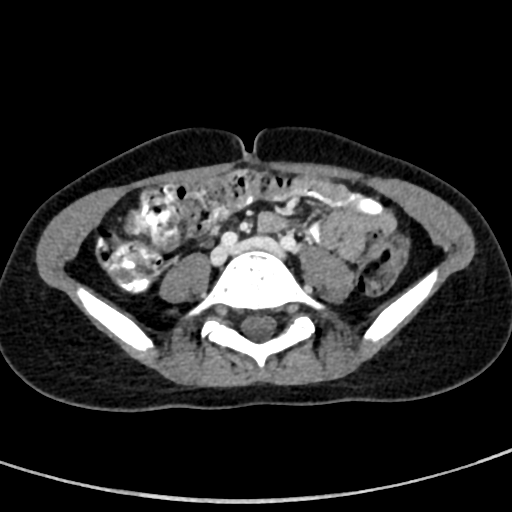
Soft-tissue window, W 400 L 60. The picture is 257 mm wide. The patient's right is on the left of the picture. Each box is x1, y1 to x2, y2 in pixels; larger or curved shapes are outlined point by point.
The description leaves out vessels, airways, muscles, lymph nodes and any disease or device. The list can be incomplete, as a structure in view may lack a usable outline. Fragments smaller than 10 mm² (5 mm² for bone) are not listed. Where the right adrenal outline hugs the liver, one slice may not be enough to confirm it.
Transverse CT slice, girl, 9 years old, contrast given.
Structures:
Small intestine: x1=229 y1=215 x2=239 y2=224; outline [264, 210, 270, 210, 284, 217, 295, 216, 297, 219, 291, 226, 286, 229, 270, 233, 260, 233, 257, 230, 257, 217, 258, 214]; outline [299, 175, 340, 182, 354, 192, 390, 207, 397, 217, 396, 229, 390, 234, 381, 226, 367, 230, 364, 234, 364, 250, 354, 263, 348, 262, 333, 251, 318, 245, 312, 238, 309, 227, 326, 211, 323, 203, 306, 195, 293, 196, 282, 201, 273, 200, 278, 195, 290, 192]. The large intestine is at outline [243, 168, 293, 176, 296, 182, 291, 190, 270, 200, 253, 202, 169, 251, 164, 256, 165, 263, 159, 275, 142, 293, 124, 290, 102, 270, 95, 254, 95, 229, 99, 225, 107, 226, 121, 238, 130, 240, 132, 237, 124, 230, 123, 223, 128, 211, 139, 206, 138, 196, 142, 190, 159, 184, 206, 180]; outline [376, 228, 381, 228, 387, 235, 395, 232, 405, 234, 410, 239, 410, 249, 405, 265, 390, 288, 380, 296, 368, 297, 356, 290, 356, 265, 359, 257, 366, 249, 366, 233]. Bones: outline [80, 288, 132, 321, 151, 341, 151, 347, 148, 347, 145, 350, 136, 349, 118, 337, 90, 314, 77, 293]; outline [250, 249, 275, 256, 300, 288, 321, 307, 315, 307, 304, 301, 289, 301, 274, 307, 254, 309, 212, 303, 197, 313, 191, 313, 210, 294, 229, 263]; outline [303, 316, 311, 321, 314, 330, 308, 337, 269, 354, 265, 358, 262, 366, 250, 355, 212, 341, 208, 333, 202, 336, 204, 324, 207, 321, 213, 320, 235, 331, 255, 344, 262, 344, 284, 334, 297, 318]; outline [434, 271, 436, 272, 436, 279, 428, 294, 400, 322, 384, 336, 375, 341, 364, 336, 378, 316, 387, 307]. The skin surface is at outline [279, 125, 329, 130, 405, 160, 453, 186, 478, 209, 510, 260, 511, 270, 510, 344, 485, 370, 449, 391, 409, 401, 112, 412, 54, 400, 24, 382, 1, 360, 1, 266, 26, 223, 43, 202, 94, 167, 168, 132, 212, 127, 249, 139].